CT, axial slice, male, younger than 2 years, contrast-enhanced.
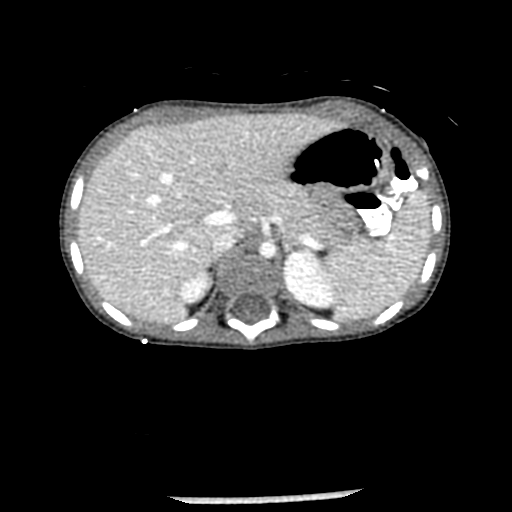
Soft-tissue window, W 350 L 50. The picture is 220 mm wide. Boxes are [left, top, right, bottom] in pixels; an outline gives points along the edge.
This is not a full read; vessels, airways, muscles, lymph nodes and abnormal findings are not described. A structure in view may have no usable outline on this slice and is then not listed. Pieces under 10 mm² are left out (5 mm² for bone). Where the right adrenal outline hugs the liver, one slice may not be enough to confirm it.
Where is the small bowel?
Outline 310,187 326,187 338,192 340,200 349,206 357,215 363,231 360,233 347,233 336,228 314,208 295,194 295,190 297,189; area 3.0 cm².
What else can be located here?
Liver: outline 278,113 316,116 340,121 344,125 327,129 296,148 258,192 242,225 231,227 212,238 209,264 184,280 175,293 177,301 187,309 186,317 171,324 153,323 127,313 103,297 86,270 78,233 83,195 96,164 138,126; area 54.8 cm²
Right kidney: outline 203,270 209,270 213,274 212,285 197,303 181,303 177,298 178,291 181,285 189,278; area 1.6 cm²
Vertebral canal: outline 245,291 259,292 264,295 267,299 268,307 266,314 259,321 243,321 236,317 232,311 232,303 234,297 237,294
Pancreas: outline 264,188 278,190 298,199 337,231 349,236 366,236 372,242 344,250 329,250 309,233 287,233 283,220 277,215 251,216 254,202; area 5.2 cm²
Stomach: outline 341,127 362,128 381,140 388,162 387,175 381,183 341,191 326,185 289,187 276,179 284,162 301,146 329,130; area 9.9 cm²
Left kidney: outline 293,250 309,252 317,256 322,262 333,291 333,303 330,307 322,309 306,305 297,300 288,290 284,278 283,262 285,256; area 4.1 cm²
Spleen: outline 419,189 423,189 429,204 430,234 425,258 416,278 397,300 380,312 356,321 335,321 332,316 337,301 336,291 323,258 388,239 402,206; area 13.7 cm²
Large bowel: outline 391,143 401,147 417,174 420,185 399,207 388,233 377,238 368,233 356,211 343,201 342,195 374,188 387,181 390,174 388,145; area 5.9 cm²
Bone: [71, 178, 83, 208]; [71, 242, 83, 273]; [102, 302, 130, 325]; [174, 319, 197, 330]; outline 273,310 277,315 275,323 271,327 263,329 252,338 248,338 239,329 232,327 228,323 228,321 233,318 246,325 251,326 262,320 267,319; [312, 319, 337, 330]; [375, 302, 401, 323]; [418, 169, 427, 177]; [421, 253, 435, 281]; [432, 206, 441, 230]
Body surface (skin): outline 332,94 359,98 392,114 421,138 439,171 451,218 449,249 439,281 420,309 388,329 358,339 265,349 210,349 158,345 133,339 105,325 84,304 62,257 58,218 68,177 79,156 101,130 121,116 160,100 189,98 224,103 264,103